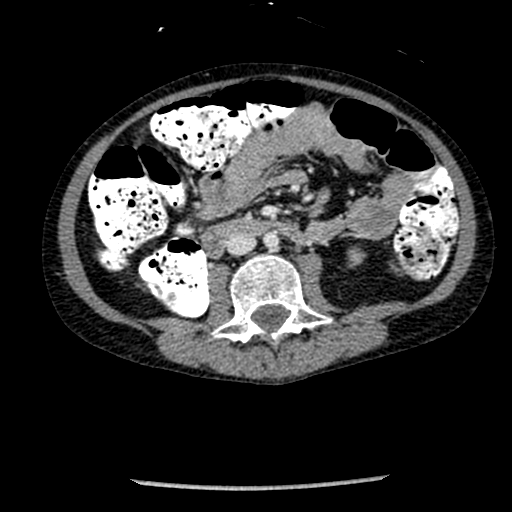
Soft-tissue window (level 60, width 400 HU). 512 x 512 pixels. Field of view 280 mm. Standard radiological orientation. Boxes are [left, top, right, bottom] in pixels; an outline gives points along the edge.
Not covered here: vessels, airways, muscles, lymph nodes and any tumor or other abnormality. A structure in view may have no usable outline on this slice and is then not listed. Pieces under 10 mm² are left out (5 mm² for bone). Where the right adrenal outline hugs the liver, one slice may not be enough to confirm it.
CT, axial slice, girl, 9 years old.
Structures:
- Duodenum: outline 230,221 281,222 300,230 305,236 305,244 303,246 298,245 275,228 259,235 240,232 230,237 223,253 219,257 209,257 203,247 203,233 206,229 215,224
- Small intestine: outline 343,97 358,98 386,109 402,126 419,136 435,156 436,163 430,172 408,188 397,209 395,227 389,234 366,236 345,229 326,241 316,242 310,240 305,231 310,220 343,218 361,196 382,197 381,181 395,170 372,149 367,149 364,154 374,167 372,172 355,171 337,155 328,156 315,148 294,155 279,155 261,173 262,178 298,168 304,171 307,180 269,187 222,217 202,219 198,216 202,207 199,179 236,156 255,128 312,102 321,102 327,108
- Large intestine: outline 116,144 149,144 163,152 185,181 186,199 182,209 166,203 168,223 165,230 128,253 126,267 110,271 96,258 96,250 105,246 94,224 88,202 88,184 102,153; outline 179,222 193,228 192,235 200,244 206,260 208,304 204,312 197,316 179,315 162,303 138,272 138,264 176,234 175,228; outline 256,78 283,78 298,82 304,89 304,99 289,113 256,125 240,149 218,168 210,171 194,169 177,148 163,145 154,137 150,118 158,108 185,97 207,94 235,82; outline 438,165 445,169 449,177 459,215 446,261 440,272 427,280 418,281 409,275 399,277 387,260 394,257 392,241 400,226 400,209 413,185 425,179
- Left kidney: [347, 246, 365, 264]
- Bones: outline 277,259 289,263 297,273 304,303 331,321 313,327 304,326 298,333 283,332 273,338 271,335 282,326 291,311 281,303 265,303 259,305 250,315 250,319 262,332 253,334 245,342 239,339 234,341 228,337 215,337 212,333 231,320 235,314 231,295 234,275 246,264 252,263 254,266 257,262 264,264
- Skin surface: outline 237,63 309,65 351,74 408,101 456,142 481,182 494,234 489,282 478,306 465,322 446,335 417,347 279,385 206,379 141,365 95,347 66,326 52,304 44,280 42,232 50,198 69,159 102,123 144,94 200,70